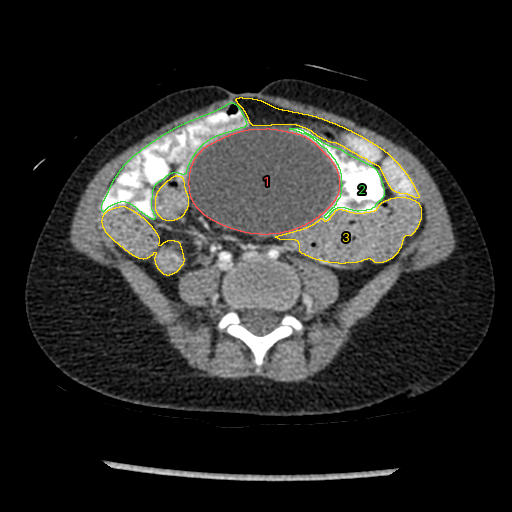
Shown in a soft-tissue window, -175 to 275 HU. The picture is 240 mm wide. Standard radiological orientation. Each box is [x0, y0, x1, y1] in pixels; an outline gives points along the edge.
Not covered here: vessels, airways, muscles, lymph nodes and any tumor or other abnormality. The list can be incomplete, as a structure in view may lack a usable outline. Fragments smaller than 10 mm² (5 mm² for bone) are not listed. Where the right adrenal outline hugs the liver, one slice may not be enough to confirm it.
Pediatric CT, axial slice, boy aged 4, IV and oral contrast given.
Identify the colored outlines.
1: urinary bladder
2: small intestine
3: large intestine
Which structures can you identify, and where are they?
| Label | Position |
|---|---|
| Small intestine | outline 230,102 239,107 247,124 211,138 196,151 186,173 170,173 154,186 151,199 154,219 124,201 109,206 103,212 101,210 102,201 113,179 133,155 173,128; outline 289,128 301,129 322,142 339,148 374,167 381,178 384,188 384,195 381,200 374,207 366,210 357,211 338,207 325,218 324,215 334,206 340,196 342,185 340,170 335,160 325,148 308,135 |
| Large intestine | outline 119,206 125,206 143,217 157,233 159,245 167,240 180,243 184,261 176,272 169,275 163,274 155,264 155,252 147,258 138,258 125,250 105,232 101,222 103,214 107,210; [155, 175, 188, 220]; outline 239,97 257,99 279,109 316,116 362,136 387,152 400,165 413,183 419,197 392,190 377,165 335,142 317,136 304,127 295,124 252,125 235,100; outline 395,197 406,197 418,202 421,219 415,231 403,238 398,252 386,261 374,262 369,258 345,263 323,261 301,253 296,240 275,237 305,228 320,218 325,221 337,209 354,213 369,212 375,210 381,202 |
| Urinary bladder | outline 266,128 305,136 331,159 339,176 335,200 312,221 280,233 249,233 210,219 190,197 188,180 194,158 204,147 225,136 |
| Bones | outline 229,313 234,313 237,316 239,325 250,333 259,337 267,335 281,326 283,324 283,319 287,316 290,316 297,320 301,327 299,329 296,329 291,326 291,333 275,341 266,350 262,358 262,362 260,364 257,364 251,348 243,340 229,333 227,326 223,328 219,326 221,320 |
| Skin surface | outline 282,79 306,80 337,88 378,106 415,134 455,178 485,240 494,278 491,319 476,351 453,376 433,388 358,411 307,417 260,417 149,407 108,397 68,377 37,342 28,321 25,292 36,243 74,169 112,128 167,94 197,86 247,92 |